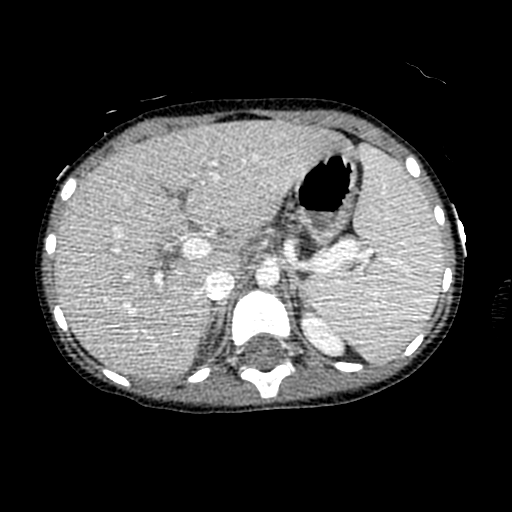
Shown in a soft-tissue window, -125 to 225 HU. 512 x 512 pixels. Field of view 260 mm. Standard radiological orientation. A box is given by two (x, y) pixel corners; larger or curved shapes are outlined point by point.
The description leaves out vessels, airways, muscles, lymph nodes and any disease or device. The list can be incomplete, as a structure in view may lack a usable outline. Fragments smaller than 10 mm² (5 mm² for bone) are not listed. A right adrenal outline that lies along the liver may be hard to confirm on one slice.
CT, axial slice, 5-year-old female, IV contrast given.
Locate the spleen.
Outline (360, 142) (389, 154) (415, 182) (433, 215) (442, 253) (439, 289) (429, 316) (395, 356) (380, 362) (370, 361) (358, 353) (324, 314) (303, 303) (299, 295) (300, 285) (307, 276) (354, 276) (376, 260) (374, 245) (351, 226) (364, 180) (364, 167) (358, 152); about 42.4 cm² on this slice.
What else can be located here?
Liver: outline (244, 122) (279, 122) (321, 128) (341, 136) (349, 148) (328, 151) (300, 171) (236, 269) (214, 269) (202, 277) (200, 290) (209, 307) (207, 326) (189, 365) (181, 374) (167, 379) (148, 379) (113, 369) (79, 340) (56, 295) (57, 245) (70, 201) (97, 166) (126, 148) (176, 132); about 109.9 cm² on this slice
Right adrenal gland: outline (217, 302) (227, 302) (225, 317) (221, 330) (216, 343) (209, 349) (213, 338) (213, 324) (211, 327) (208, 340) (201, 348) (205, 342); about 1.3 cm² on this slice
Spinal canal: (246, 336)-(280, 366)
Left adrenal gland: (288, 271)-(299, 307)
Stomach: outline (337, 151) (348, 154) (357, 165) (356, 195) (351, 214) (343, 229) (325, 247) (321, 247) (300, 220) (294, 198) (294, 184) (314, 162); about 11.5 cm² on this slice
Left kidney: outline (305, 308) (308, 308) (318, 315) (339, 335) (345, 345) (345, 350) (341, 355) (328, 355) (316, 348) (308, 340) (301, 326) (301, 319); about 3.2 cm² on this slice
Skeleton: (45, 234)-(56, 252); (54, 306)-(66, 329); (61, 178)-(75, 199); (104, 369)-(128, 385); (189, 368)-(209, 382); (232, 290)-(289, 345); outline (282, 364) (290, 364) (292, 369) (287, 375) (281, 379) (275, 395) (271, 397) (263, 397) (260, 391) (251, 381) (244, 379) (241, 376) (242, 372) (248, 368) (252, 368) (260, 372) (266, 373) (270, 372); (336, 362)-(361, 371); (405, 334)-(422, 355); (406, 158)-(419, 176); (434, 206)-(444, 224); (442, 268)-(451, 290)
Outer skin contour: outline (288, 96) (334, 100) (367, 112) (406, 140) (437, 175) (455, 207) (465, 236) (461, 296) (451, 326) (439, 346) (418, 369) (394, 385) (355, 401) (325, 407) (276, 408) (245, 413) (182, 413) (141, 405) (89, 383) (58, 350) (36, 290) (34, 262) (38, 234) (46, 205) (62, 171) (111, 128) (157, 106) (210, 98) (275, 99)